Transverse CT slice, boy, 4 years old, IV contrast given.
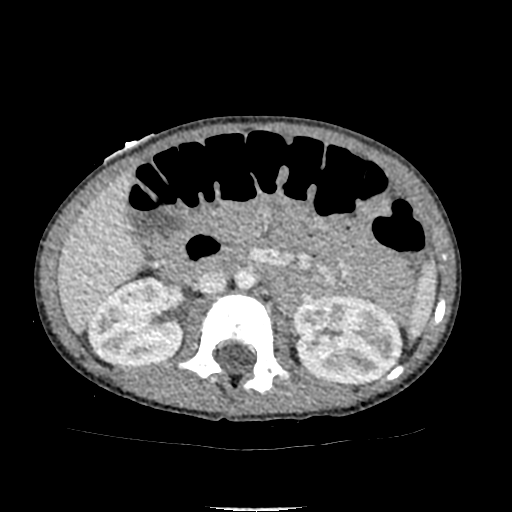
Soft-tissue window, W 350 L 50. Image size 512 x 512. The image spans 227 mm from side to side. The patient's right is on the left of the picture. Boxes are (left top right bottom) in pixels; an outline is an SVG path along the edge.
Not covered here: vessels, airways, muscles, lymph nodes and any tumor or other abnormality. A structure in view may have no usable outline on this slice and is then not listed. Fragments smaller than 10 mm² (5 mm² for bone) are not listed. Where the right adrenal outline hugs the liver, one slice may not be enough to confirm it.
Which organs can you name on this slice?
Liver, spleen, duodenum, small intestine, large intestine, right kidney and left kidney.
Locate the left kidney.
Outline M331 296H352L372 302L386 311L397 326L401 351L394 363L376 378L360 383L331 381L315 375L302 363L297 349L299 334L294 325L296 311L312 300Z.
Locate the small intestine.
Outline M272 195L306 204L316 218L324 220L353 216L362 205L386 197L385 205L370 216L367 225L377 246L405 258L415 267L416 279L407 326L401 327L377 302L349 293L313 296L303 292L300 295L303 302L293 309H286L275 300L270 283L279 267L294 260L291 252L257 247L246 255L211 231L189 232L191 224L209 207L248 210L262 198Z.
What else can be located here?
- Liver: outline M130 168L126 192L127 220L141 261L128 278L98 303L85 327L77 332L70 325L60 300L58 272L62 248L68 232L84 209L109 183Z
- Spleen: outline M427 260L432 263L436 273V286L433 304L429 317L421 332L414 339H410L409 324L414 297L424 264Z
- Duodenum: outline M196 232L212 234L243 257L272 265L275 268L273 275L269 279H265L248 268H241L229 276L216 270H209L188 284L169 280L163 270L167 257L180 242Z
- Large intestine: outline M250 128L284 134L299 133L352 148L380 164L391 179V187L383 196L363 202L352 214L325 218L318 217L307 203L278 194L263 195L249 208L210 205L190 223L160 265H146L130 226L128 211L129 187L137 165L153 153L186 140Z; outline M397 196H407L411 200L425 230L427 251L420 263L383 248L373 239L370 233L369 222L372 216L383 209L391 198Z
- Right kidney: outline M147 278L181 289L183 298L179 304L154 314L149 320L152 325L176 323L182 331L181 341L171 355L155 363L129 366L107 361L94 350L90 341L92 317L112 293Z
- Bones: outline M238 294L253 298L264 307L270 321L273 356L287 374H276L272 378L271 387L263 392L244 386L254 378L257 352L253 346L235 337L218 342L211 351L221 370L219 372L202 377L180 365L198 352L203 323L213 305L219 298Z; (387 366 402 379); (435 300 445 322)
- Skin surface: outline M237 117L296 118L361 134L409 162L439 199L451 225L460 259V296L455 320L443 348L430 366L411 384L384 401L339 416L271 421L203 419L149 407L97 385L73 368L49 339L36 304L34 268L42 235L64 199L106 158L135 140L193 122Z